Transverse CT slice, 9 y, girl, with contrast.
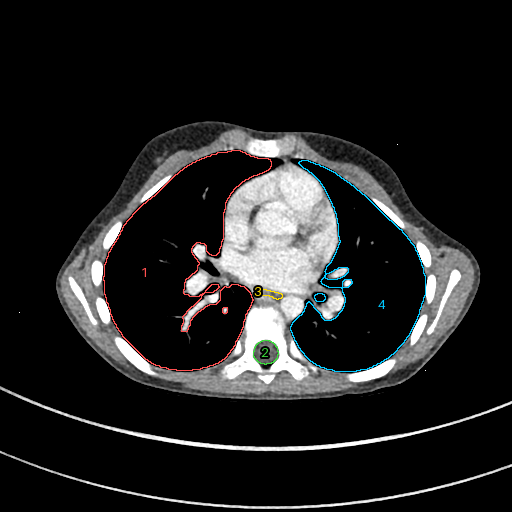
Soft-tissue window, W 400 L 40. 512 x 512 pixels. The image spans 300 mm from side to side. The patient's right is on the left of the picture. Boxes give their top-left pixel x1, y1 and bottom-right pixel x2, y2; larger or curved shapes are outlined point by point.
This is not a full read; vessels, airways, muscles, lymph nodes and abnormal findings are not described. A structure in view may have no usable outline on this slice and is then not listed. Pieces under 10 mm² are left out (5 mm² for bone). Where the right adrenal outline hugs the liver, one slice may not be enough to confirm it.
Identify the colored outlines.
1: right lung
2: spinal canal
3: esophagus
4: left lung
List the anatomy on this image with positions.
| Label | Position |
|---|---|
| Right lung | outline [231, 150, 268, 158, 271, 166, 243, 181, 230, 194, 223, 213, 223, 239, 219, 252, 211, 255, 199, 242, 192, 247, 199, 264, 185, 280, 183, 292, 198, 296, 211, 284, 219, 287, 213, 292, 205, 292, 186, 312, 182, 317, 181, 330, 187, 330, 198, 311, 220, 299, 220, 290, 224, 286, 244, 286, 253, 300, 235, 345, 224, 359, 200, 369, 160, 367, 145, 359, 116, 327, 104, 294, 104, 264, 126, 221, 175, 174, 196, 160] |
| Right nipple region | x1=152 y1=145 x2=170 y2=165 |
| Heart | outline [285, 162, 295, 164, 318, 181, 336, 221, 335, 250, 305, 293, 283, 292, 240, 281, 225, 270, 221, 258, 228, 200, 244, 183] |
| Spinal canal | x1=253 y1=340 x2=278 y2=364 |
| Esophagus | x1=254 y1=288 x2=282 y2=299 |
| Left lung | outline [301, 160, 335, 172, 364, 194, 407, 236, 423, 267, 425, 295, 409, 335, 393, 354, 367, 369, 334, 371, 316, 365, 300, 350, 290, 330, 292, 322, 308, 301, 325, 320, 334, 318, 345, 301, 340, 287, 328, 287, 320, 281, 340, 241, 338, 224, 324, 188, 298, 163] with a hole [339, 267, 346, 267, 348, 271, 336, 279, 325, 277]; x1=314 y1=293 x2=325 y2=301 |
| Bones | outline [70, 277, 78, 285, 84, 295, 91, 314, 96, 321, 95, 324, 93, 324, 90, 321, 82, 303, 71, 288, 69, 283]; x1=91 y1=261 x2=102 y2=285; x1=96 y1=298 x2=109 y2=323; x1=103 y1=222 x2=121 y2=248; outline [116, 338, 120, 338, 126, 342, 148, 364, 149, 368, 153, 373, 151, 374, 143, 371, 134, 365, 120, 351, 115, 342]; outline [167, 176, 169, 176, 169, 178, 156, 191, 146, 199, 141, 200, 143, 196, 152, 187]; outline [269, 307, 275, 310, 281, 319, 282, 336, 286, 344, 288, 356, 300, 364, 302, 366, 301, 370, 307, 372, 307, 374, 300, 379, 296, 379, 286, 369, 276, 372, 270, 371, 272, 365, 279, 357, 279, 350, 277, 345, 270, 339, 262, 339, 254, 345, 252, 351, 252, 357, 258, 363, 261, 371, 246, 369, 235, 377, 227, 377, 224, 372, 225, 367, 240, 358, 245, 351, 248, 315, 254, 308]; x1=235 y1=342 x2=241 y2=353; x1=248 y1=140 x2=279 y2=156; x1=258 y1=374 x2=274 y2=383; x1=290 y1=341 x2=301 y2=358; outline [388, 360, 394, 360, 394, 364, 385, 374, 379, 377, 364, 381, 352, 381, 349, 378, 349, 375, 351, 374, 369, 370]; outline [375, 199, 389, 208, 402, 221, 403, 225, 395, 222, 386, 214, 374, 201]; x1=411 y1=315 x2=427 y2=344; x1=418 y1=242 x2=431 y2=266; x1=426 y1=275 x2=436 y2=302; outline [455, 269, 460, 273, 460, 278, 452, 288, 442, 308, 433, 331, 428, 333, 427, 330, 437, 315, 440, 302, 449, 281, 450, 274] |
| Skin surface | outline [201, 121, 227, 122, 273, 132, 321, 133, 357, 144, 386, 163, 418, 210, 471, 253, 479, 270, 479, 282, 472, 302, 455, 329, 418, 371, 396, 385, 364, 395, 294, 403, 225, 401, 176, 395, 145, 387, 121, 373, 90, 346, 71, 322, 58, 297, 60, 269, 86, 227, 111, 199, 142, 149, 168, 130] |